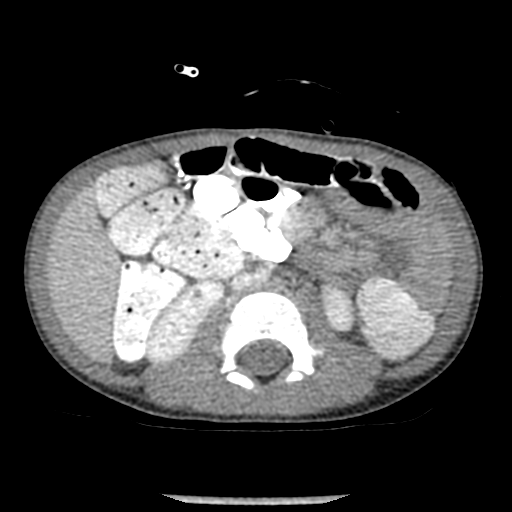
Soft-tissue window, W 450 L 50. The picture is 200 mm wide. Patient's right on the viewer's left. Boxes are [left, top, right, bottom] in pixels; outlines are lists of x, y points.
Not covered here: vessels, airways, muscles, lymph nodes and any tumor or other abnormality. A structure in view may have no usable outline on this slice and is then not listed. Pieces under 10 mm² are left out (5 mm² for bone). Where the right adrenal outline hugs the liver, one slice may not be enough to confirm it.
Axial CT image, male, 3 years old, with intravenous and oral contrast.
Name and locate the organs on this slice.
[{"structure": "liver", "location": ["outline 88,183 93,186 97,221 120,262 110,324 113,360 109,364 91,359 69,339 56,317 47,286 47,253 55,224 67,203"]},
{"structure": "large intestine", "location": ["outline 154,156 172,158 177,188 230,235 243,257 243,265 227,280 205,277 189,283 153,321 141,358 133,363 124,363 117,358 112,339 123,259 99,218 96,179 113,166", "outline 375,276 384,276 400,285 433,320 435,331 431,339 405,359 388,361 378,357 367,349 358,331 356,292 365,281"]},
{"structure": "right kidney", "location": ["outline 204,280 219,280 224,289 222,298 207,313 189,347 182,355 165,363 152,363 146,357 146,348 150,331 157,318 182,291"]},
{"structure": "small intestine", "location": ["outline 243,134 260,134 310,150 385,161 406,171 435,206 451,243 452,283 443,312 434,318 404,285 384,273 370,275 350,295 328,281 316,283 274,265 249,263 232,234 179,187 174,161 174,152 178,150"]},
{"structure": "left kidney", "location": ["outline 324,283 331,284 340,288 349,297 352,305 353,314 353,324 349,329 335,330 329,325 322,301 322,285"]},
{"structure": "bones", "location": ["outline 261,293 290,300 300,314 308,343 321,353 312,357 312,373 302,371 301,379 289,382 286,378 292,371 293,363 289,348 271,338 250,341 233,356 236,366 233,371 246,376 253,383 253,387 248,389 228,380 228,371 221,371 225,357 221,346 235,305 246,297"]},
{"structure": "skin surface", "location": ["outline 211,126 282,127 368,140 422,162 452,185 477,235 482,284 469,335 455,358 439,375 411,395 352,419 308,424 228,424 170,420 137,411 94,391 55,360 36,330 24,288 26,241 42,200 67,171 104,150 155,135"]}]